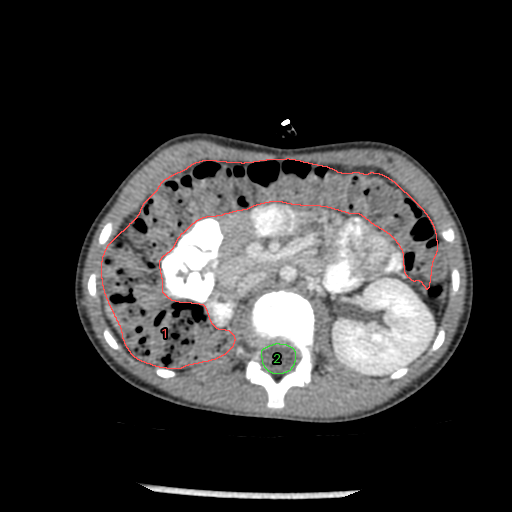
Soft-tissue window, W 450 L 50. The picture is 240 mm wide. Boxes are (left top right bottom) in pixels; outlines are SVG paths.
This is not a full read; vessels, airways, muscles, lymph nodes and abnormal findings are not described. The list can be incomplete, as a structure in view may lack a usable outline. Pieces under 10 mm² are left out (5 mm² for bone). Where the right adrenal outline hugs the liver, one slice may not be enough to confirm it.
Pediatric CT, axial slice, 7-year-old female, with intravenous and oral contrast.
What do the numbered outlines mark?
1: large intestine
2: spinal canal
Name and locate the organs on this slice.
Large intestine: outline M286 158L327 166L342 173H379L394 181L424 210L435 229L437 251L429 287L426 289L420 281L407 277L399 245L388 233L360 214L319 205L265 202L197 220L159 261L162 291L172 300L203 304L211 322L234 335L233 346L215 359L181 368L159 367L134 357L124 343L102 285L101 261L107 245L137 216L143 203L164 179L195 162L243 163Z
Small intestine: outline M267 204L308 207L358 217L396 245L401 253V268L395 274L372 277L357 287L332 293L323 284L324 227L315 222L299 235L259 238L224 257L213 271L212 287L202 301L174 296L168 291L161 261L194 225L206 218L238 214Z
Duodenum: (208 290 237 326); outline M310 250H314L321 258V270L318 274H308L295 265L291 264H283L274 269H264L262 267V265L267 262L288 258Z
Pancreas: outline M237 255H241L252 259L257 264V267L245 273L238 280L234 288L228 290L219 285L217 279V271L222 263Z
Spinal canal: (261 343 295 373)
Left kidney: outline M378 278H394L403 282L427 307L435 321L433 337L425 350L411 362L385 375L363 373L346 365L336 357L332 344V327L340 318L386 325L382 309L366 311L360 303L364 288Z
Bones: (88 274 96 295); (99 223 111 244); (104 330 118 349); (156 369 174 378); outline M273 291L300 295L309 302L314 316L312 343L307 346L311 363L310 380L302 386H291L284 394V404L280 408L269 407L266 389L246 377L248 364L254 361L259 364L262 371L279 383L295 370L302 359L301 351L291 341L281 336L263 337L256 332L252 324L254 304L264 294Z; (391 367 407 378); (432 330 444 350); (442 229 454 241); (452 269 459 291)
Skin surface: outline M195 133L225 136L279 150L374 141L402 150L425 168L446 195L461 224L472 270L471 308L465 330L449 359L427 383L400 402L373 415L340 423H311L229 415L179 405L135 387L106 363L88 337L78 313L76 270L82 245L105 203L142 160L169 140Z